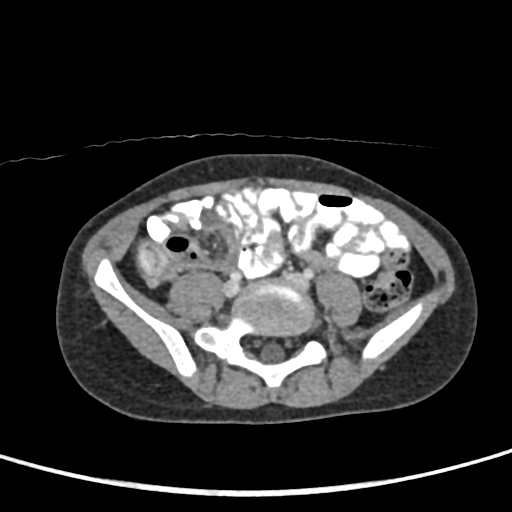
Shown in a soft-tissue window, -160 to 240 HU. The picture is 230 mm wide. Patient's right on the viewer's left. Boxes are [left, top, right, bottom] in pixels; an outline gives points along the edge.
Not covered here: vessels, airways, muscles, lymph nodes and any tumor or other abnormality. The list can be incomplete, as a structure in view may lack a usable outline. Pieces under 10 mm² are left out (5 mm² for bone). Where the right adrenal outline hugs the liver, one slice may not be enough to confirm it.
Axial CT image, 4 y, girl, with contrast.
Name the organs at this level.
Small intestine and large intestine.
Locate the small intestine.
Outline 246,186 354,196 387,216 405,235 412,250 385,247 379,255 378,268 365,277 318,268 293,255 278,269 249,279 240,268 217,272 202,269 180,271 161,243 147,231 146,217 149,214 161,212 178,202 218,196.
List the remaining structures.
Large intestine: [132, 238, 176, 280]; [362, 249, 414, 315]
Skeleton: outline 105,259 109,262 119,284 128,297 147,314 171,326 180,335 195,365 195,370 190,375 183,375 178,370 165,342 148,323 121,300 96,283 95,275 98,267; outline 234,319 240,319 252,328 251,331 241,335 238,341 242,353 249,360 254,360 262,365 281,364 298,356 306,345 312,341 317,342 323,348 325,356 317,363 303,365 291,371 281,380 279,385 269,386 254,371 230,363 226,358 220,357 215,352 207,350 197,343 195,339 197,331 209,327 223,331 230,326; outline 418,304 421,305 421,309 418,316 402,334 376,356 364,357 364,350 376,333
Outer skin contour: outline 240,152 298,153 336,163 414,204 454,237 471,270 477,315 469,351 444,386 425,400 396,411 275,424 164,424 126,417 95,399 77,382 62,355 56,329 60,275 74,237 94,215 155,176 205,156